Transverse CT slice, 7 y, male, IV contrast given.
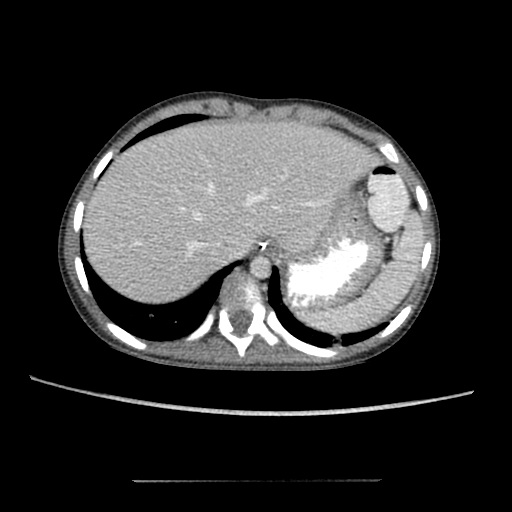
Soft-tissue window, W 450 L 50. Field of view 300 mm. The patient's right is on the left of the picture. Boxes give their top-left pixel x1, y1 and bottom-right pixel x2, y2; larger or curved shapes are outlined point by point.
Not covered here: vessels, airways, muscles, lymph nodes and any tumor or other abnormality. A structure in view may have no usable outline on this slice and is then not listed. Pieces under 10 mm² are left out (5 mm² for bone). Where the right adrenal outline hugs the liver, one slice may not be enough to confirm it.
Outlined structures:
Liver: outline [272, 121, 293, 121, 327, 130, 361, 146, 380, 160, 343, 191, 324, 228, 310, 246, 288, 252, 273, 237, 259, 236, 245, 255, 219, 266, 186, 294, 164, 302, 143, 301, 125, 295, 96, 271, 84, 246, 86, 209, 102, 177, 121, 154, 144, 140, 180, 128]
Right lung: outline [86, 263, 117, 294, 133, 302, 151, 306, 171, 304, 188, 298, 217, 272, 229, 266, 231, 268, 222, 279, 217, 296, 203, 320, 192, 331, 175, 339, 154, 340, 127, 331, 101, 309, 88, 282]; outline [182, 114, 198, 115, 200, 116, 200, 118, 153, 133, 134, 141, 134, 139, 140, 133, 151, 126, 167, 118]
Spinal canal: outline [237, 309, 245, 309, 250, 311, 252, 314, 252, 320, 250, 324, 243, 331, 237, 331, 230, 323, 230, 313]
Esophagus: x1=256 y1=240 x2=277 y2=255
Left lung: outline [274, 270, 277, 271, 279, 276, 279, 292, 281, 295, 281, 303, 294, 318, 305, 327, 330, 336, 331, 339, 327, 344, 324, 346, 320, 346, 300, 339, 293, 335, 281, 323, 275, 310, 268, 301, 268, 287, 270, 283, 270, 278]; x1=343 y1=331 x2=372 y2=344
Stomach: outline [350, 192, 381, 238, 381, 262, 370, 278, 347, 299, 324, 308, 295, 307, 288, 302, 284, 292, 284, 255, 311, 250]
Spleen: outline [410, 212, 417, 213, 422, 227, 419, 265, 411, 286, 386, 316, 372, 325, 352, 331, 320, 329, 298, 317, 303, 311, 337, 308, 363, 294, 391, 257]
Large intestine: outline [379, 165, 390, 165, 398, 171, 410, 197, 410, 203, 401, 226, 396, 231, 390, 233, 380, 230, 373, 223, 368, 210, 368, 175, 374, 167]
Bones: x1=73 y1=202 x2=84 y2=230; x1=75 y1=257 x2=87 y2=290; x1=93 y1=152 x2=112 y2=177; outline [108, 324, 113, 324, 117, 326, 144, 344, 145, 346, 143, 348, 137, 348, 126, 343, 113, 334, 107, 326]; x1=189 y1=315 x2=212 y2=339; outline [255, 303, 261, 304, 264, 308, 265, 313, 262, 321, 268, 331, 276, 337, 277, 341, 271, 345, 259, 333, 255, 333, 245, 348, 243, 355, 241, 356, 236, 346, 220, 331, 220, 312, 226, 309, 225, 311, 232, 327, 232, 330, 230, 332, 232, 335, 238, 338, 247, 337, 249, 335, 248, 328, 253, 319, 253, 312, 251, 310, 251, 307]; outline [270, 312, 273, 312, 281, 326, 296, 339, 311, 346, 331, 350, 335, 353, 329, 357, 321, 357, 307, 354, 291, 346, 279, 333, 276, 332, 268, 324, 267, 318]; x1=380 y1=143 x2=398 y2=162; outline [408, 306, 410, 307, 410, 310, 405, 319, 393, 331, 387, 335, 382, 336, 381, 334, 390, 324, 391, 321, 404, 308]; x1=416 y1=186 x2=427 y2=210; x1=421 y1=242 x2=431 y2=268
Skin surface: outline [200, 91, 255, 98, 304, 98, 334, 104, 378, 125, 412, 161, 435, 206, 439, 257, 425, 303, 410, 327, 390, 347, 366, 361, 330, 369, 201, 369, 157, 363, 119, 351, 105, 343, 80, 316, 68, 294, 58, 262, 60, 224, 74, 188, 100, 150, 131, 119, 164, 100]